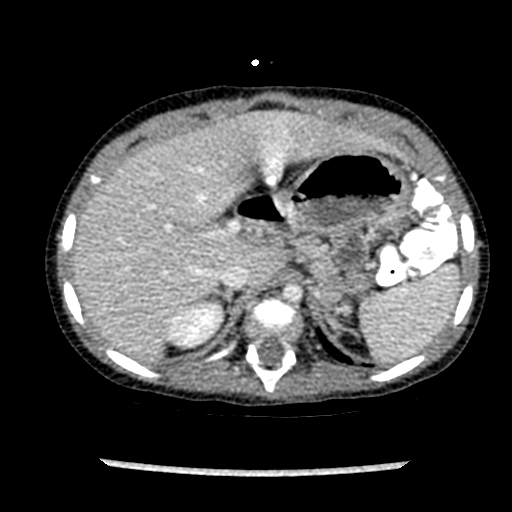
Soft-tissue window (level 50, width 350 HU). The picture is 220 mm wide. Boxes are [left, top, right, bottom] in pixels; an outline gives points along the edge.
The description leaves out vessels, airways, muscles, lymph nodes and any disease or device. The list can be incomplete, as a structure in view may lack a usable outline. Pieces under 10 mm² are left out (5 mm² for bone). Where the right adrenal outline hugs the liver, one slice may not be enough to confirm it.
Pediatric CT, axial slice, boy aged 2, with intravenous and oral contrast.
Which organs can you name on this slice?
Spinal canal, liver, spleen, stomach, pancreas, small intestine, large intestine, right adrenal gland, left adrenal gland and right kidney.
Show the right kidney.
Outline 211,299 217,300 222,308 221,319 215,331 204,341 194,346 183,346 173,342 168,332 168,326 173,317 180,310 190,305; 3.4 cm².
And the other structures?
Spinal canal: outline 265,335 280,335 285,341 285,351 281,358 276,362 265,362 260,357 258,343 260,338
Liver: outline 263,112 295,113 353,128 388,142 406,158 374,148 331,149 295,159 246,183 219,208 214,219 253,242 288,250 285,261 258,285 219,283 174,309 165,324 154,365 128,355 97,328 80,299 75,241 88,205 101,185 137,152 232,118; 63.8 cm²
Spleen: outline 451,265 458,269 458,287 451,309 439,330 423,346 405,357 388,361 375,357 361,322 362,302 370,296 421,279; 11.1 cm²
Stomach: outline 347,151 382,154 410,175 413,196 409,208 401,216 351,230 309,233 269,232 241,222 218,219 218,214 254,182 262,180 275,188 287,166; 21.0 cm²
Pancreas: outline 305,235 313,235 322,239 339,268 343,285 341,295 334,303 330,304 325,300 313,273 294,255 290,247 290,239; 3.7 cm²
Small intestine: outline 366,229 372,229 376,231 375,237 369,250 366,267 360,272 353,272 344,269 334,254 331,246 332,239 343,234; 2.6 cm²
Large intestine: outline 410,168 424,176 448,200 456,224 458,252 451,261 428,273 377,288 374,285 374,268 378,247 383,239 406,230 416,218 416,180; 10.0 cm²
Right adrenal gland: [224, 289, 233, 300]
Left adrenal gland: outline 325,313 332,315 337,322 342,326 355,329 358,333 358,340 353,333 342,328 340,329 340,336 338,336 330,325
Bones: [62, 214, 75, 249]; [64, 282, 83, 323]; [92, 177, 99, 182]; outline 108,350 112,350 133,360 156,375 152,377 143,376 126,369 116,363 108,355; outline 250,345 253,345 255,347 258,356 257,365 263,370 267,371 275,371 279,369 282,366 282,360 288,350 291,350 294,354 295,362 278,378 274,383 273,389 271,391 266,389 264,382 257,374 252,364 246,358; outline 272,300 277,300 293,310 294,312 291,316 290,321 281,326 278,326 275,323 270,327 266,326 256,317 254,309 264,301; [372, 356, 423, 381]; [437, 176, 444, 180]; [454, 286, 472, 324]; [460, 214, 473, 251]
Skin surface: outline 218,85 327,86 370,92 405,106 435,133 477,202 485,225 490,260 487,292 477,324 462,351 446,368 407,389 381,397 247,408 185,401 128,389 101,375 76,352 55,317 45,276 46,239 62,192 94,143 125,115 169,94